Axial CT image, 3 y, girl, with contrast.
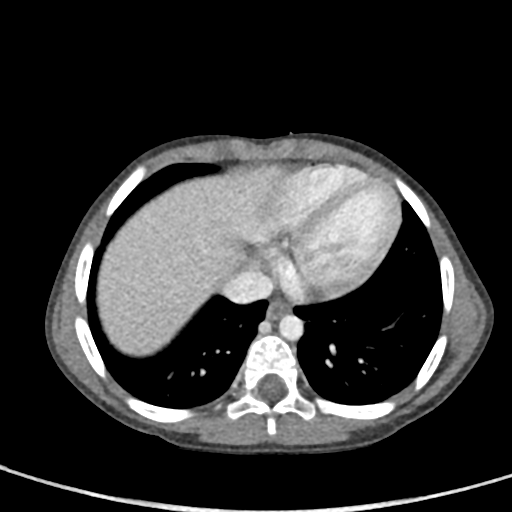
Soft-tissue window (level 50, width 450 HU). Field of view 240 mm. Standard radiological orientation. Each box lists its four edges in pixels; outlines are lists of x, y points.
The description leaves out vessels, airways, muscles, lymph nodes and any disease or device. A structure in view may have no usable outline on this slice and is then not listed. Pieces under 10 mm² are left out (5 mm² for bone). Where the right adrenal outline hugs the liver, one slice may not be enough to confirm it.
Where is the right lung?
Outline (172, 164) (205, 164) (214, 166) (216, 170) (179, 181) (149, 199) (124, 221) (104, 246) (96, 273) (94, 301) (101, 329) (109, 343) (126, 356) (146, 358) (167, 347) (214, 296) (222, 296) (236, 304) (259, 300) (267, 303) (265, 315) (257, 325) (229, 387) (211, 401) (185, 408) (155, 405) (123, 388) (108, 371) (88, 320) (92, 263) (102, 246) (110, 218) (140, 183).
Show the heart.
Outline (314, 164) (350, 166) (384, 181) (398, 197) (401, 220) (384, 256) (363, 282) (341, 295) (299, 304) (282, 295) (257, 247) (246, 242) (245, 236) (253, 220) (287, 179) (300, 168).
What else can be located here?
- Liver: outline (264, 165) (290, 166) (293, 171) (247, 226) (242, 238) (249, 246) (244, 269) (227, 277) (160, 350) (137, 356) (116, 348) (100, 319) (97, 287) (104, 254) (122, 226) (149, 202) (183, 182)
- Spinal canal: outline (270, 374) (275, 374) (280, 377) (284, 383) (283, 395) (279, 400) (274, 402) (264, 401) (260, 398) (257, 393) (258, 382) (262, 378)
- Esophagus: left=267, top=300, right=289, bottom=321
- Left lung: outline (404, 203) (411, 207) (425, 228) (439, 266) (441, 318) (437, 335) (415, 376) (395, 393) (373, 403) (333, 401) (313, 388) (300, 365) (298, 343) (306, 330) (306, 321) (295, 313) (295, 308) (337, 300) (361, 287) (392, 247) (402, 226)
- Skeleton: outline (87, 244) (89, 244) (92, 249) (92, 256) (85, 295) (81, 302) (78, 299) (75, 291) (75, 275) (80, 254); outline (77, 318) (81, 318) (86, 323) (89, 329) (91, 337) (103, 364) (103, 376) (100, 375) (92, 367) (82, 349) (75, 327) (75, 322); outline (139, 168) (143, 169) (143, 175) (141, 179) (113, 211) (108, 214) (107, 209) (115, 193) (122, 184); outline (130, 399) (161, 408) (184, 410) (187, 411) (190, 415) (175, 422) (156, 421) (134, 410) (128, 403); outline (248, 392) (253, 398) (262, 401) (266, 404) (270, 410) (268, 412) (263, 412) (259, 414) (255, 412) (246, 412) (232, 419) (228, 415) (228, 406) (237, 402); outline (266, 336) (276, 336) (291, 350) (295, 360) (293, 366) (296, 370) (295, 386) (298, 394) (313, 406) (314, 414) (311, 418) (305, 419) (295, 411) (281, 413) (273, 410) (275, 405) (289, 393) (283, 378) (277, 373) (266, 373) (252, 388) (249, 390) (246, 388) (246, 361) (250, 349) (256, 341); left=268, top=418, right=275, bottom=434; outline (317, 400) (347, 406) (363, 406) (391, 403) (393, 404) (393, 407) (387, 413) (376, 418) (347, 418) (340, 415) (324, 412) (319, 406); outline (397, 180) (404, 184) (421, 202) (429, 219) (429, 225) (426, 225) (424, 223) (410, 203) (404, 197) (398, 187) (396, 182); outline (443, 336) (445, 337) (446, 341) (440, 360) (427, 381) (417, 389) (416, 384) (418, 374) (434, 345); outline (444, 257) (446, 257) (449, 260) (453, 269) (454, 276) (452, 303) (448, 310) (446, 309) (444, 304) (440, 267) (441, 260)
- Outer skin contour: outline (300, 132) (341, 136) (380, 152) (404, 170) (435, 201) (491, 302) (493, 321) (479, 358) (456, 388) (428, 413) (372, 445) (347, 451) (301, 455) (192, 451) (121, 423) (72, 384) (54, 360) (46, 339) (46, 310) (50, 293) (82, 219) (106, 187) (131, 162) (167, 142) (204, 134) (266, 138)